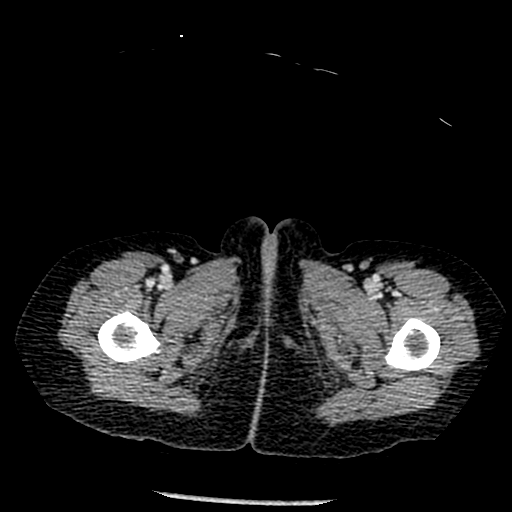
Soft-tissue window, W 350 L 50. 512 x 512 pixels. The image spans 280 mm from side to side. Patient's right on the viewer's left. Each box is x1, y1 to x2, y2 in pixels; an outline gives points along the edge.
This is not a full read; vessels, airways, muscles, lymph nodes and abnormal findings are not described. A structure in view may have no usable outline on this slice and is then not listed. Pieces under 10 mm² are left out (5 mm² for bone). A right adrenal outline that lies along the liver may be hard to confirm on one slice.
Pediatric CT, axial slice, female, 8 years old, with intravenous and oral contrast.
Structures:
[{"structure": "right proximal femur", "location": ["x1=98 y1=313 x2=157 y2=360"], "area": "about 6.1 cm² on this slice"},
{"structure": "left proximal femur", "location": ["x1=386 y1=319 x2=439 y2=369"], "area": "about 5.7 cm² on this slice"},
{"structure": "outer skin contour", "location": ["outline [244, 218, 270, 223, 301, 220, 331, 248, 341, 248, 361, 240, 396, 240, 431, 246, 458, 257, 483, 277, 502, 307, 499, 332, 477, 383, 440, 432, 422, 441, 345, 459, 281, 457, 250, 450, 195, 451, 99, 435, 58, 412, 45, 400, 22, 359, 16, 331, 34, 290, 60, 258, 92, 242, 139, 232, 175, 232, 210, 246, 217, 243, 231, 225]"]}]